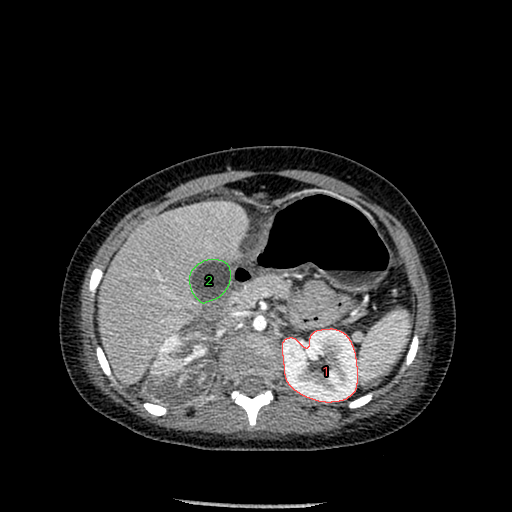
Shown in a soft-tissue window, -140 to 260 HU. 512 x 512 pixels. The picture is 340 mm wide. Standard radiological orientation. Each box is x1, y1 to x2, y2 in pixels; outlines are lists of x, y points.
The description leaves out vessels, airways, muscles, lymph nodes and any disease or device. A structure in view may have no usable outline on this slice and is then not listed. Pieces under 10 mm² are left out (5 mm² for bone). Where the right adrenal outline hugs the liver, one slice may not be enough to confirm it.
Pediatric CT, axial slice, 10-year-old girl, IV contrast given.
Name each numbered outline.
1: left kidney
2: gallbladder
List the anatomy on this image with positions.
| Structure | Location |
|---|---|
| Spinal canal | x1=238 y1=374 x2=265 y2=395 |
| Liver | outline [205, 201, 230, 202, 243, 209, 248, 230, 238, 246, 242, 254, 233, 262, 207, 256, 190, 267, 187, 283, 191, 296, 200, 307, 198, 314, 161, 341, 135, 383, 124, 384, 110, 365, 100, 333, 99, 298, 106, 272, 124, 242, 143, 223, 164, 212] |
| Gallbladder | x1=189 y1=259 x2=230 y2=303 |
| Spleen | outline [396, 308, 405, 309, 410, 316, 409, 329, 403, 347, 386, 372, 372, 381, 361, 383, 359, 378, 359, 354, 362, 343, 374, 324, 386, 313] |
| Stomach | outline [313, 192, 327, 192, 353, 203, 379, 231, 389, 249, 390, 265, 382, 280, 373, 287, 363, 291, 342, 289, 310, 265, 279, 272, 258, 272, 252, 268, 250, 258, 262, 243, 276, 211, 290, 200] |
| Pancreas | outline [267, 275, 279, 276, 288, 283, 289, 293, 286, 298, 279, 296, 269, 296, 261, 298, 247, 309, 237, 309, 230, 306, 229, 296, 232, 293, 243, 288, 257, 278] |
| Duodenum | x1=202 y1=300 x2=224 y2=322; x1=231 y1=264 x2=253 y2=289 |
| Small intestine | x1=289 y1=278 x2=358 y2=331 |
| Right kidney | outline [194, 325, 204, 325, 211, 332, 207, 354, 216, 361, 216, 371, 211, 385, 196, 401, 177, 407, 167, 407, 148, 400, 143, 395, 143, 385, 163, 342] |
| Left kidney | outline [330, 328, 343, 332, 351, 341, 356, 358, 357, 383, 355, 391, 346, 399, 325, 402, 306, 397, 288, 384, 284, 374, 282, 342, 292, 337, 306, 348, 314, 331] |
| Skeleton | x1=90 y1=268 x2=101 y2=290; x1=97 y1=348 x2=110 y2=374; x1=144 y1=403 x2=165 y2=415; outline [235, 391, 249, 398, 254, 398, 267, 391, 271, 393, 272, 398, 269, 401, 269, 403, 263, 405, 258, 410, 256, 420, 253, 425, 250, 424, 246, 411, 240, 405, 237, 404, 235, 399, 232, 397, 232, 393]; x1=350 y1=395 x2=371 y2=407; x1=406 y1=337 x2=418 y2=363 |
| Outer skin contour | outline [246, 146, 302, 146, 354, 160, 394, 185, 413, 206, 434, 239, 453, 291, 453, 350, 445, 376, 433, 398, 413, 420, 398, 430, 367, 443, 333, 449, 210, 451, 140, 435, 92, 408, 72, 383, 60, 347, 60, 300, 68, 264, 88, 229, 115, 199, 147, 176, 196, 156] |